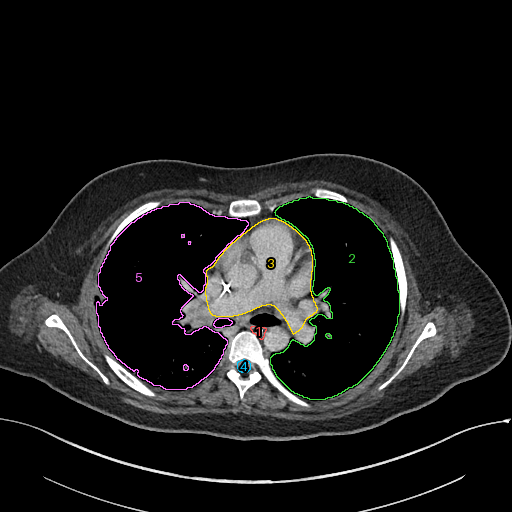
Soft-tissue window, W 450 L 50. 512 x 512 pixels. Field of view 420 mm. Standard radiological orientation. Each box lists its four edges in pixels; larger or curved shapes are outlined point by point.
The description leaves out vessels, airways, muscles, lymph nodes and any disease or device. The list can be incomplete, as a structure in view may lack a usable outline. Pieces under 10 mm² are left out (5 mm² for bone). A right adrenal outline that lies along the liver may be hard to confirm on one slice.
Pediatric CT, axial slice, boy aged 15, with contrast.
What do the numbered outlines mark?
1: esophagus
2: left lung
3: heart
4: spinal canal
5: right lung
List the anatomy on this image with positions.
| Label | Position |
|---|---|
| Right lung | outline (179, 202) (189, 202) (215, 216) (246, 220) (248, 225) (203, 270) (205, 284) (201, 292) (179, 274) (177, 276) (181, 286) (193, 296) (181, 308) (182, 317) (172, 323) (184, 328) (186, 334) (206, 326) (218, 332) (227, 344) (214, 369) (198, 383) (186, 389) (165, 389) (139, 377) (136, 369) (133, 371) (127, 367) (108, 348) (96, 313) (96, 302) (101, 305) (107, 299) (98, 286) (98, 273) (110, 245) (131, 222) (151, 210); left=213, top=318, right=232, bottom=327 |
| Heart | outline (268, 218) (276, 218) (291, 226) (306, 240) (311, 250) (310, 290) (317, 310) (293, 334) (273, 305) (262, 305) (233, 316) (215, 316) (210, 313) (206, 301) (206, 270) (232, 242) |
| Spinal canal | left=237, top=359, right=250, bottom=372 |
| Esophagus | left=250, top=326, right=266, bottom=339 |
| Left lung | outline (308, 196) (343, 202) (374, 222) (387, 241) (399, 292) (397, 324) (379, 360) (357, 384) (325, 399) (309, 399) (294, 393) (276, 376) (270, 364) (270, 357) (282, 352) (292, 339) (305, 346) (314, 339) (316, 327) (309, 322) (311, 318) (317, 314) (332, 317) (329, 304) (323, 300) (330, 289) (328, 287) (318, 295) (312, 291) (315, 265) (312, 246) (294, 226) (274, 212) (283, 204) |
| Bones | outline (53, 314) (55, 314) (62, 321) (82, 355) (97, 368) (107, 379) (107, 382) (105, 382) (100, 374) (78, 353) (70, 337) (61, 328) (46, 325) (45, 321); outline (106, 357) (110, 358) (121, 366) (147, 388) (153, 395) (147, 395) (142, 393) (127, 384) (111, 368); outline (151, 202) (157, 204) (154, 207) (148, 209) (132, 219) (113, 238) (112, 237) (119, 225) (130, 214) (143, 205); outline (231, 369) (235, 370) (239, 374) (238, 377) (241, 380) (248, 380) (250, 378) (250, 374) (255, 371) (260, 375) (260, 378) (243, 393) (242, 397) (240, 397) (240, 391) (238, 387) (227, 375) (227, 373); outline (242, 332) (248, 332) (255, 336) (261, 348) (261, 355) (265, 360) (267, 360) (267, 365) (273, 377) (285, 390) (304, 402) (306, 405) (299, 404) (284, 394) (268, 379) (257, 363) (245, 357) (235, 362) (233, 362) (229, 358) (231, 342) (238, 334); left=230, top=200, right=259, bottom=216; outline (318, 190) (325, 190) (339, 194) (343, 196) (346, 200) (343, 201) (340, 199) (327, 196) (324, 197) (323, 196) (326, 195) (324, 193) (320, 193) (317, 195) (316, 192); outline (429, 322) (431, 322) (434, 325) (436, 329) (435, 334) (433, 336) (424, 338) (414, 348) (410, 357) (395, 377) (382, 388) (380, 388) (404, 364) (408, 354) (425, 326); outline (392, 242) (394, 243) (401, 257) (407, 285) (405, 304) (403, 308) (400, 299) (400, 286) (398, 281) (398, 275) (392, 252) |
| Skin surface | outline (311, 154) (351, 154) (382, 162) (406, 174) (429, 195) (454, 238) (487, 275) (510, 311) (510, 350) (494, 367) (459, 383) (428, 405) (372, 429) (348, 435) (286, 441) (226, 439) (203, 433) (160, 433) (140, 429) (97, 413) (33, 377) (0, 368) (0, 267) (37, 242) (74, 195) (91, 180) (114, 168) (146, 160) (181, 160) (213, 167) (245, 168) |